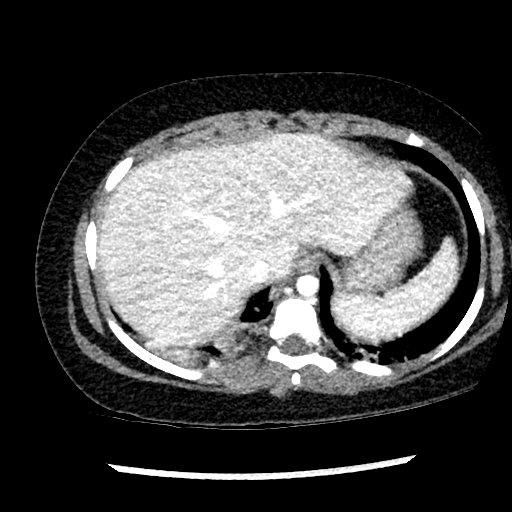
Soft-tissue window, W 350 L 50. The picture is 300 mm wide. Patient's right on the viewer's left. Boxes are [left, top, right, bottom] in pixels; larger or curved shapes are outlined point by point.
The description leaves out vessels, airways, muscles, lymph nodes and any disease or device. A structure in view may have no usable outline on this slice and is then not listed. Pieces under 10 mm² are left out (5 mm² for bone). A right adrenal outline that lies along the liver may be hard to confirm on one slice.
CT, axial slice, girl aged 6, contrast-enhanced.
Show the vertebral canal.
At [280, 333, 310, 357].
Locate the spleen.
Outline 447,235 453,237 457,246 458,277 450,297 431,317 405,333 380,343 352,337 336,324 330,312 334,292 378,296 403,285 427,265.
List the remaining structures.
- Liver: outline 285,132 324,135 346,145 376,167 397,166 413,184 413,193 393,207 370,240 351,255 341,256 310,243 301,245 288,271 277,279 252,288 229,325 218,335 200,343 177,345 154,341 137,333 112,305 100,266 102,221 117,186 138,167 168,154 207,145 246,142
- Esophagus: [298, 255, 317, 272]
- Left lung: [321, 277, 331, 315]; outline 398,144 423,150 436,158 451,173 468,206 479,244 477,282 463,316 446,337 441,340 437,339 433,345 429,345 426,349 419,342 416,348 408,339 408,335 435,318 456,296 464,281 470,261 470,230 466,214 454,190 411,157 401,153 395,147
- Stomach: outline 406,200 415,206 423,220 423,254 405,271 396,285 385,291 347,291 342,281 340,259 361,251 373,238 384,219
- Bone: [85, 224, 96, 267]; outline 128,158 131,160 131,164 127,172 111,189 108,189 106,187 106,181 109,175 118,164; outline 111,322 116,324 124,333 148,352 186,370 197,371 200,374 199,377 195,379 181,377 160,369 143,360 121,342 112,330 110,326; outline 272,347 276,347 281,353 289,356 303,356 312,353 317,353 322,357 331,360 335,366 330,371 325,371 317,365 309,363 294,370 268,357 268,353; [270, 298, 319, 342]; [292, 373, 299, 383]; [354, 361, 389, 375]; [408, 135, 421, 145]; outline 479,290 483,291 483,296 481,304 473,321 463,335 449,349 439,355 438,353 442,346 466,314 476,293; outline 464,181 470,185 479,202 483,214 482,231 479,229 477,225 464,192 462,185
- Body surface (skin): outline 268,72 350,72 394,80 440,100 466,119 480,135 510,213 510,298 485,367 468,390 426,405 346,421 312,425 194,427 150,423 108,410 85,395 59,363 40,318 34,271 38,237 48,203 77,150 113,111 145,92 194,78